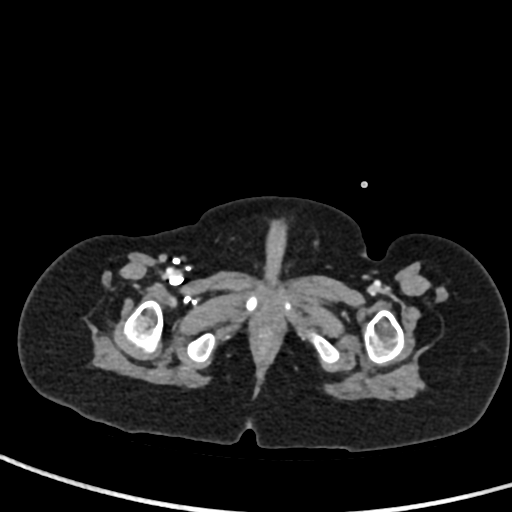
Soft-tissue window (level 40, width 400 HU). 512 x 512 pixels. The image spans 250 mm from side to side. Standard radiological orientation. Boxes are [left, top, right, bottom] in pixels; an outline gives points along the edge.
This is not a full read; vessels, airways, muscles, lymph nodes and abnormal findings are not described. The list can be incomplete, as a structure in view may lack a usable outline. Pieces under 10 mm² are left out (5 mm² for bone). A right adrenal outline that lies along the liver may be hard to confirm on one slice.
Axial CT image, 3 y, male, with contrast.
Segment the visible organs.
Rectum at [259, 326, 271, 338]. Right proximal femur at [123, 300, 162, 353]. The left proximal femur is at [364, 310, 403, 362]. Other bones at [187, 334, 214, 361]; [248, 300, 255, 308]; [286, 302, 291, 310]; [313, 335, 338, 362]. The outer skin contour is at outline 257,196 303,198 336,208 353,220 367,245 376,252 402,236 429,234 455,242 479,261 510,312 511,340 510,363 489,405 477,421 449,437 391,449 360,452 271,449 251,439 212,444 121,431 91,421 47,399 30,384 18,355 20,316 34,284 58,256 88,238 109,234 152,234 188,224 226,202.